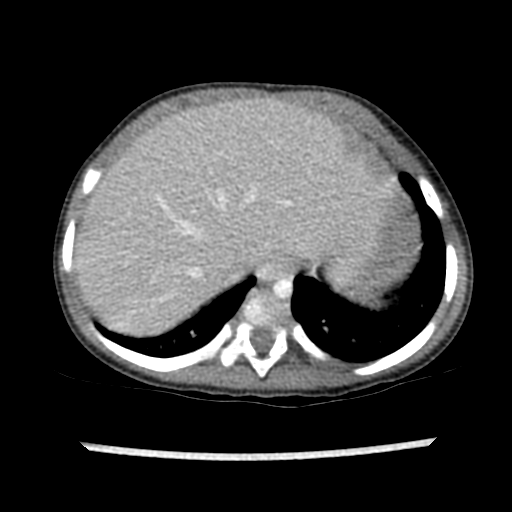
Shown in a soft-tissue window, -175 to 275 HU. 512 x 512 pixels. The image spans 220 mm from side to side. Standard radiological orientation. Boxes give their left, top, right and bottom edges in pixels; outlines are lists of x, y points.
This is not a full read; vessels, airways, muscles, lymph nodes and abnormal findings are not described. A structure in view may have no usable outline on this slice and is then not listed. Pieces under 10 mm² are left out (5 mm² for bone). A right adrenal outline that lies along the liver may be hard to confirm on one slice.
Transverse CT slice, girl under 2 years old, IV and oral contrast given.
Outlined structures:
Spinal canal: left=250, top=325, right=273, bottom=352
Right lung: outline (251, 277) (255, 282) (246, 292) (234, 314) (208, 342) (191, 351) (168, 357) (148, 355) (125, 347) (102, 332) (103, 329) (136, 339) (160, 336) (173, 330) (217, 297); 6.4 cm²
Left lung: outline (403, 173) (416, 182) (425, 204) (439, 222) (445, 248) (441, 297) (424, 326) (401, 346) (365, 361) (342, 359) (316, 344) (295, 318) (292, 313) (294, 281) (299, 276) (312, 278) (339, 298) (370, 313) (386, 313) (399, 308) (407, 299) (406, 284) (422, 259) (424, 247) (420, 212) (400, 180); 17.5 cm²
Esophagus: left=258, top=259, right=291, bottom=280; 1.1 cm²
Liver: outline (258, 100) (285, 100) (324, 111) (347, 151) (383, 191) (385, 215) (358, 270) (346, 281) (333, 282) (325, 277) (316, 263) (296, 253) (262, 253) (226, 273) (216, 295) (164, 329) (146, 334) (125, 334) (103, 324) (89, 307) (81, 288) (78, 232) (105, 176) (136, 140) (172, 116) (219, 102); 89.5 cm²
Stomach: outline (401, 200) (406, 202) (416, 215) (417, 240) (415, 245) (385, 280) (367, 291) (361, 291) (349, 280) (364, 265) (389, 211) (396, 201); 5.6 cm²
Bones: left=62, top=220, right=74, bottom=269; left=83, top=169, right=100, bottom=193; outline (226, 324) (229, 326) (231, 333) (222, 342) (213, 355) (210, 356) (200, 354) (197, 361) (191, 365) (170, 371) (156, 371) (131, 362) (107, 347) (99, 337) (100, 336) (123, 348) (145, 356) (155, 358) (172, 358) (191, 354) (201, 350) (217, 336); outline (242, 323) (245, 323) (251, 327) (249, 330) (249, 342) (255, 351) (252, 356) (261, 361) (271, 356) (270, 350) (275, 343) (276, 337) (282, 330) (285, 331) (285, 350) (262, 376) (257, 372) (246, 354) (243, 352) (239, 352) (231, 364) (227, 366) (224, 365) (221, 361) (222, 351) (236, 338) (237, 329); left=247, top=306, right=254, bottom=315; left=293, top=325, right=322, bottom=356; outline (430, 324) (432, 324) (433, 326) (430, 336) (420, 348) (405, 359) (373, 373) (361, 374) (356, 372) (356, 370) (372, 365) (386, 356) (397, 351) (410, 342); left=420, top=179, right=442, bottom=214; left=445, top=245, right=457, bottom=299
Skin surface: outline (232, 80) (315, 84) (360, 96) (388, 114) (431, 161) (465, 227) (473, 283) (467, 312) (457, 332) (424, 367) (395, 381) (339, 397) (270, 399) (174, 393) (123, 375) (91, 353) (74, 334) (58, 299) (52, 254) (60, 211) (78, 169) (104, 137) (143, 102) (182, 86)